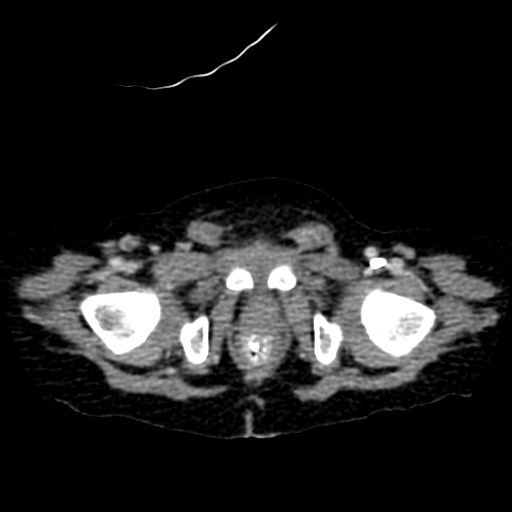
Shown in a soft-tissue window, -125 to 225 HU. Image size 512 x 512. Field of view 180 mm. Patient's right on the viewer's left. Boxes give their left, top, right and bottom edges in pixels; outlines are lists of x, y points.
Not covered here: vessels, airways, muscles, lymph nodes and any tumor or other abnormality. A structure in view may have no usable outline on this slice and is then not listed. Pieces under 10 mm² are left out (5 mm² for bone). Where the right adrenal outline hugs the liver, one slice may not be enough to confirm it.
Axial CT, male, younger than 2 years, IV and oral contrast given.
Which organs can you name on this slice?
Urinary bladder, rectum, right proximal femur and left proximal femur.
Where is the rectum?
Outline (253, 327) (268, 328) (276, 333) (279, 339) (277, 350) (274, 356) (262, 366) (250, 366) (246, 364) (239, 356) (235, 346) (236, 334) (243, 329).
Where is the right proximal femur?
Outline (147, 290) (151, 291) (159, 302) (159, 317) (140, 343) (127, 351) (116, 353) (88, 321) (82, 309) (82, 302) (100, 295).
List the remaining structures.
Urinary bladder: outline (260, 291) (268, 292) (276, 299) (279, 307) (279, 312) (276, 316) (268, 319) (255, 319) (248, 317) (244, 313) (244, 307) (247, 300) (253, 294)
Left proximal femur: outline (379, 288) (384, 292) (417, 302) (433, 312) (433, 322) (428, 330) (405, 353) (395, 354) (382, 348) (373, 341) (364, 327) (362, 320) (364, 301) (372, 291)
Other bones: outline (201, 317) (204, 317) (207, 320) (208, 349) (205, 359) (199, 363) (194, 363) (190, 361) (186, 355) (184, 346) (180, 339) (180, 334) (185, 324) (191, 324); left=226, top=268, right=252, bottom=290; left=268, top=266, right=295, bottom=290; outline (316, 315) (322, 316) (329, 324) (335, 324) (338, 326) (341, 332) (341, 339) (339, 341) (335, 356) (329, 363) (326, 364) (321, 362) (316, 357) (314, 350) (314, 318)
Skin surface: outline (260, 176) (282, 176) (310, 184) (339, 201) (359, 221) (379, 230) (433, 227) (510, 242) (511, 270) (503, 319) (489, 359) (472, 391) (464, 397) (450, 396) (401, 411) (380, 411) (364, 419) (316, 427) (301, 433) (235, 439) (172, 431) (125, 417) (83, 415) (62, 403) (46, 399) (26, 368) (10, 326) (0, 270) (1, 238) (17, 228) (56, 222) (75, 222) (100, 228) (119, 216) (153, 212) (204, 188)